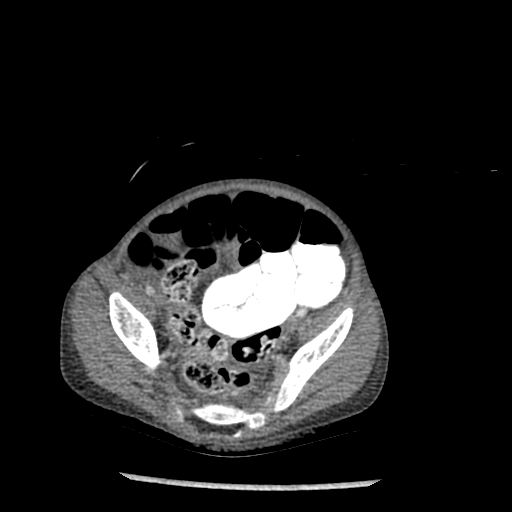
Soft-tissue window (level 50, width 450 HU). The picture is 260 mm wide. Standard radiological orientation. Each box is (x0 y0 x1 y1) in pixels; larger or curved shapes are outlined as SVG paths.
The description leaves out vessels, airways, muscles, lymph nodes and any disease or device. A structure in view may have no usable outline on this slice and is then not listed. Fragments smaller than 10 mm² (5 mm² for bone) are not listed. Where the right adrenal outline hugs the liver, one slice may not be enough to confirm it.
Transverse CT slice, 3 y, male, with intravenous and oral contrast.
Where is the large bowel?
Outline M245 190L279 196L319 210L335 223L342 241L337 244L295 242L278 252L262 250L251 263L218 275L209 282L201 297L200 310L203 321L216 332L231 338H245L278 324L283 326L278 348L257 367L222 359H187L174 348L165 321L161 287L147 271H141L130 263L126 254L128 244L158 214L207 194H222L233 199Z; area 45.6 cm².
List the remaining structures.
Small bowel: outline M296 243L339 248L340 256L346 261V275L332 301L315 309L297 304L281 322L245 336L226 334L205 320L203 299L214 280L253 264L263 252H286Z; area 22.5 cm²
Rectum: (179 358 256 399); area 6.2 cm²
Bone: outline M114 292H118L128 301L143 315L152 327L155 334L159 361L153 368L139 360L115 332L109 314V298Z; outline M210 405L231 407L236 410H240L246 414L260 413L264 416L263 424L256 427H250L247 421H238L232 423H215L199 416L194 411Z; outline M347 308L352 310V320L342 342L309 377L294 400L283 409L275 410L281 385L290 371L289 363L295 353L331 325Z
Body surface (skin): outline M231 180L266 181L292 188L317 203L354 239L385 319L388 360L385 379L376 398L352 417L288 443L250 451L221 452L197 447L87 401L64 378L59 345L64 301L74 281L91 263L128 237L172 199L203 186Z